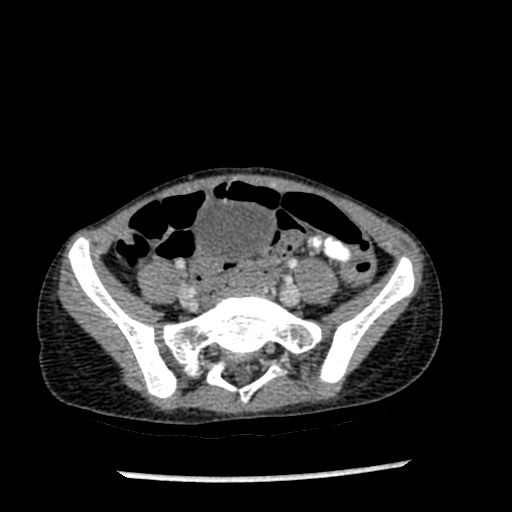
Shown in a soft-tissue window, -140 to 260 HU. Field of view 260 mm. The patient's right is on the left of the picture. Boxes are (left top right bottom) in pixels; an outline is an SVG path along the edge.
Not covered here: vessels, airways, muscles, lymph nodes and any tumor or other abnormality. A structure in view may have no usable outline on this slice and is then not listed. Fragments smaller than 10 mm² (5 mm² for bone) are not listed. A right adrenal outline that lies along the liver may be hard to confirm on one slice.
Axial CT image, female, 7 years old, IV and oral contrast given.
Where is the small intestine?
Outline M234 178L280 189L275 209L268 212L235 201L210 203L199 217V252L196 256L178 260L149 259L132 272L121 264L114 251L115 241L126 219L140 205L182 188Z; outline M311 232L319 234L324 237L333 238L343 244L350 251L352 255L351 260L348 262H340L325 256L323 253H316L307 249L306 238L308 234Z.
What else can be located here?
- Large intestine: outline M294 187L322 194L356 221L373 247L376 261L373 279L358 287L344 285L341 272L354 255L338 239L309 231L294 253L282 263L276 279L269 286L230 291L211 306L203 307L199 290L190 278V265L199 258L244 259L260 251L268 242L283 192Z
- Urinary bladder: outline M226 203L256 208L270 219L265 241L247 255L240 257L212 255L203 247L200 223L204 214L212 206Z
- Skeleton: outline M81 237L88 242L92 266L111 298L132 319L153 328L154 343L159 356L175 378V389L169 396L159 397L149 392L128 340L118 325L80 285L68 255L74 243Z; outline M250 296L264 298L297 318L315 324L320 329V339L299 353L270 340L253 351L243 353L233 352L217 342L208 343L200 352L202 356L197 359L196 372L190 374L185 368L187 365L177 359L165 342L164 327L192 320L213 309L222 300Z; (207 363 235 391); outline M273 365L277 366L280 369L281 373L274 370L273 372L276 375L253 391L246 401H243L239 391L242 388L248 386L262 377Z; outline M403 257L411 263L414 279L412 290L384 310L368 326L355 346L343 375L335 382L323 380L320 377L322 367L332 346L336 330L343 323L354 318L375 299L388 283Z
- Outer skin contour: outline M253 167L290 172L350 196L398 221L417 237L433 262L442 297L439 342L425 370L401 391L358 407L294 417L204 425L174 426L117 419L78 409L57 399L46 386L40 370L36 313L46 272L65 241L85 226L180 177L207 169Z